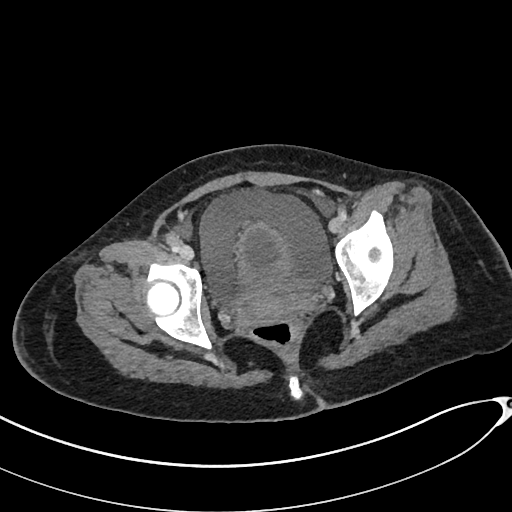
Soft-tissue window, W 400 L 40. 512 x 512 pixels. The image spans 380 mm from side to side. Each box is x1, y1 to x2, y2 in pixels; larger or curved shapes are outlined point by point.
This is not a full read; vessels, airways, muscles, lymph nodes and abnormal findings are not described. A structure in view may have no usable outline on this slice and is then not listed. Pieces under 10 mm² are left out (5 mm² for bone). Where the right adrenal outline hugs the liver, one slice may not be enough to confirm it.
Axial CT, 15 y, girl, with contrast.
Anatomy:
[{"structure": "right femoral head", "location": ["outline [158, 282, 169, 284, 176, 290, 178, 294, 177, 307, 171, 313, 163, 316, 157, 315, 152, 312, 146, 305, 146, 295, 148, 290]"], "area": "4.9 cm²"},
{"structure": "small intestine", "location": ["outline [189, 214, 192, 217, 191, 237, 189, 239, 184, 239, 178, 233, 178, 225]"], "area": "1.6 cm²"},
{"structure": "urinary bladder", "location": ["outline [255, 222, 271, 226, 281, 236, 293, 263, 293, 269, 288, 275, 280, 279, 262, 281, 246, 278, 238, 271, 234, 253, 236, 240, 250, 224]"], "area": "14.9 cm²"},
{"structure": "rectum", "location": ["outline [294, 313, 301, 316, 302, 327, 297, 343, 296, 365, 291, 368, 276, 349, 250, 335, 246, 330, 248, 326, 253, 323]"], "area": "9.3 cm²"},
{"structure": "uterus and cervix", "location": ["outline [266, 293, 275, 293, 280, 295, 285, 301, 286, 308, 279, 315, 267, 318, 256, 318, 250, 312, 250, 301, 254, 297]"], "area": "4.3 cm²"},
{"structure": "other bones", "location": ["outline [152, 264, 182, 264, 197, 270, 202, 286, 200, 317, 211, 344, 210, 348, 175, 338, 156, 323, 155, 319, 157, 317, 167, 316, 179, 309, 182, 303, 182, 296, 180, 288, 172, 281, 160, 278, 148, 281, 147, 278]", "x1=290 y1=378 x2=300 y2=397", "outline [374, 210, 381, 215, 392, 246, 392, 269, 381, 293, 356, 315, 351, 290, 337, 262, 335, 249, 346, 235, 359, 229]"]},
{"structure": "skin surface", "location": ["outline [264, 144, 313, 148, 381, 168, 416, 172, 436, 178, 456, 190, 477, 213, 510, 260, 511, 344, 442, 365, 387, 391, 342, 407, 299, 419, 263, 423, 171, 421, 102, 409, 55, 392, 25, 369, 14, 349, 14, 321, 24, 297, 49, 268, 175, 168, 215, 152]"]}]